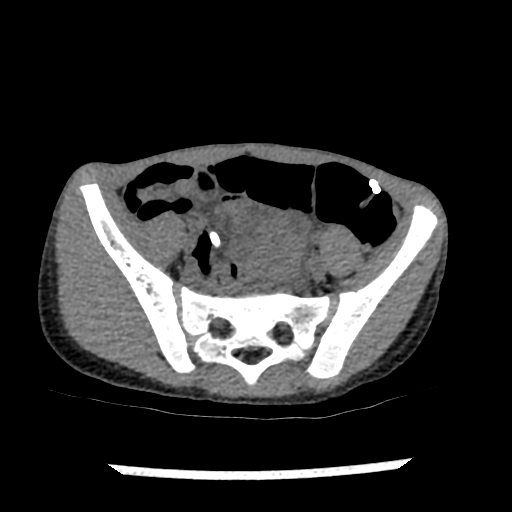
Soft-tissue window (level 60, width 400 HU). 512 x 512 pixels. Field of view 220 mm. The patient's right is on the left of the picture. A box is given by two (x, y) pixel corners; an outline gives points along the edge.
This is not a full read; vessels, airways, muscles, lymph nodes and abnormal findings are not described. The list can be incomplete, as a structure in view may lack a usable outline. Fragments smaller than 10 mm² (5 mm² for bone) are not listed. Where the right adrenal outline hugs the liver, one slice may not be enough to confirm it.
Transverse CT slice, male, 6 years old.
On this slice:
Small bowel: outline (239, 154) (247, 154) (243, 195) (248, 200) (265, 208) (311, 218) (306, 246) (306, 279) (299, 287) (256, 288) (222, 294) (196, 291) (186, 276) (187, 231) (182, 220) (167, 211) (151, 221) (143, 221) (122, 204) (124, 185) (149, 164) (158, 161) (209, 164); (394, 204)-(400, 216). The large bowel is at outline (252, 155) (312, 165) (338, 161) (355, 168) (367, 177) (373, 193) (384, 191) (391, 197) (396, 220) (394, 232) (383, 244) (364, 249) (344, 225) (325, 223) (304, 212) (272, 207) (249, 198) (244, 190) (248, 157). Bone: outline (86, 184) (97, 185) (109, 214) (126, 241) (171, 280) (178, 323) (185, 338) (188, 357) (194, 366) (190, 371) (179, 372) (167, 360) (130, 283) (101, 243) (80, 189); outline (183, 287) (213, 298) (280, 293) (299, 298) (326, 296) (329, 305) (326, 316) (315, 326) (311, 345) (302, 350) (303, 355) (294, 359) (286, 357) (269, 365) (250, 384) (234, 367) (206, 361) (194, 350) (195, 343) (203, 334) (193, 335) (183, 325) with a hole (212, 317) (222, 317) (230, 323) (232, 331) (228, 336) (221, 338) (211, 334) (208, 328) with a hole (279, 321) (292, 328) (294, 338) (289, 345) (281, 346) (271, 337) (271, 329) with a hole (249, 345) (264, 346) (272, 352) (256, 364) (246, 364) (231, 354) (236, 348); outline (416, 206) (427, 208) (436, 217) (437, 222) (430, 236) (377, 303) (351, 343) (339, 371) (330, 377) (320, 378) (312, 375) (307, 370) (337, 311) (340, 294) (355, 292) (365, 287) (391, 263) (408, 233). Body surface (skin): outline (208, 144) (287, 146) (337, 154) (415, 182) (437, 199) (447, 224) (447, 257) (439, 297) (425, 335) (401, 365) (379, 379) (328, 401) (299, 407) (254, 407) (164, 397) (118, 387) (81, 373) (54, 351) (38, 315) (38, 272) (52, 213) (68, 179) (79, 168) (94, 162) (129, 163).